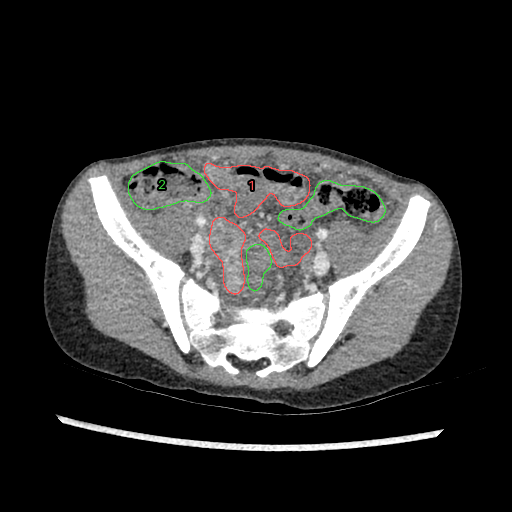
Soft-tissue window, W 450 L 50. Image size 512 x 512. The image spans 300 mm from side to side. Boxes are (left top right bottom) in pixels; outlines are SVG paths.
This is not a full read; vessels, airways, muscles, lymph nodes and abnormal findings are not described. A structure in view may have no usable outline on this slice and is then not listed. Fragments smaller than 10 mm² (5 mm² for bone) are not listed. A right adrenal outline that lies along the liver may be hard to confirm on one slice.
CT, axial slice, 10 y, male, IV contrast given.
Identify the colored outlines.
1: small bowel
2: large bowel
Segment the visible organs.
Large bowel: outline M159 161L187 164L203 177L210 189V196L203 202L185 200L154 209H144L137 206L128 193V182L133 174Z; (246 244 271 291); outline M323 180H330L341 185L363 186L374 191L384 205L385 212L383 216L378 221L371 222L350 216L341 208H338L316 217L309 226L300 230L285 225L278 220V215L282 210L302 208L313 195L317 184Z
Small bowel: outline M206 163L220 167L250 165L260 168L269 166L279 170H292L308 178L309 192L303 201L290 206L281 205L270 193L253 212L238 217L234 213L236 193L217 188L204 173Z; (209 217 245 294); outline M265 228L274 230L278 234L282 246L288 251L291 248L290 237L296 233L306 234L311 240V247L297 264L279 267L276 265L267 245L258 236L259 233Z
Bone: outline M102 175L106 176L129 223L140 237L161 256L177 264L184 273L178 286V299L180 317L188 337L191 330L185 320L182 288L185 281L191 279L202 289L217 295L219 308L210 326L215 330L242 323V319H237L239 310L265 308L275 313L294 300L318 292L323 294L325 308L319 329L307 341L311 349L324 327L330 287L365 268L382 252L400 224L411 197L419 195L430 205L413 249L366 290L322 358L309 366L308 356L282 371L260 377L256 373L272 363L267 356L243 359L228 352L225 359L238 371L231 374L221 365L211 366L191 343L187 352L180 348L145 270L114 242L98 217L88 180Z with a hole M278 319L287 320L294 326L290 336L279 339L275 335L269 325Z
Body surface (skin): outline M219 138H266L322 146L415 180L439 198L451 219L459 245L461 303L451 345L427 375L404 387L355 403L328 409L300 410L164 389L115 377L81 365L60 348L44 310V268L52 220L71 181L99 160Z